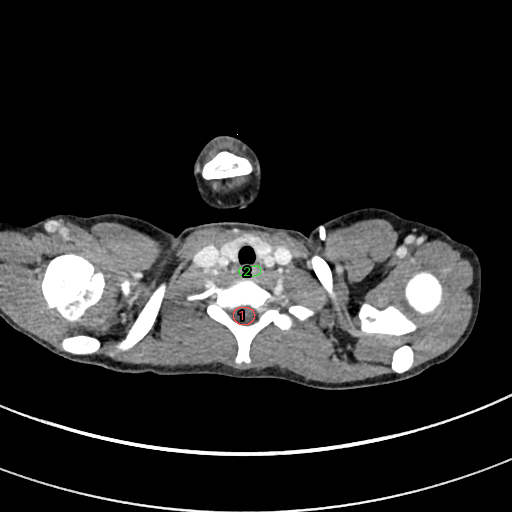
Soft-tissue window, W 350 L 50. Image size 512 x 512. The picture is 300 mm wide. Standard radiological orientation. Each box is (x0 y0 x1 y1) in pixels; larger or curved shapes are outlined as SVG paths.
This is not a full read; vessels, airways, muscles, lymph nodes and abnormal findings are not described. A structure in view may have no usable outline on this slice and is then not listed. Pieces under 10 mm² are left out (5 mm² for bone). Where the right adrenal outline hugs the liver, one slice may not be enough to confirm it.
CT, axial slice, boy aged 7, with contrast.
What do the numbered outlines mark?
1: spinal canal
2: esophagus
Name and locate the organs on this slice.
Spinal canal: outline M238 307H248L253 310L255 315L250 323L239 324L234 320L233 312Z
Esophagus: (238 265 260 276)
Bones: outline M68 254L86 260L93 267L94 274L100 273L102 275L104 283L99 299L88 306L76 319H68L55 306L50 307L42 291V282L50 262L59 256Z; outline M77 336H86L89 338H93L99 343L98 348L95 351L88 353H74L66 350L63 346L64 340L67 338Z; outline M162 286L164 287L163 296L151 327L146 334L132 346L125 349L121 348L119 346L126 339L142 310L153 294Z; (122 281 129 293); outline M244 281L253 282L270 296L256 308L248 303L233 307H223L222 309L234 322L241 326H251L257 323L268 310H276L280 314L287 316L291 323L287 329L280 328L273 321L264 326L251 340L248 353L250 360L248 362L243 360L237 362L238 344L236 337L227 326L212 318L207 312L209 306L217 304L218 295L214 292L200 299H189V297L205 292L209 289L207 285L210 283L218 289L225 290Z; outline M224 151L246 159L249 162L251 170L247 174L238 176L211 179L205 178L202 174L204 166L220 152Z; (289 306 312 319); outline M315 256L321 258L327 264L331 272V292L325 288L312 267V259Z; (319 227 325 239); outline M364 304H367L378 311H382L392 306L410 321L415 326V328L411 331L399 335L365 332L361 327L362 321L359 316Z; outline M403 346H408L411 349L413 353V360L411 365L406 370L398 372L392 368V360L394 352Z; outline M422 273L429 274L435 278L441 289L439 302L433 309L426 312H421L416 309L410 303L406 296V288L408 283L415 276Z
Skin surface: outline M224 136L235 138L249 147L260 167L256 194L233 214L242 220L308 231L348 212L375 208L431 226L467 246L479 262L481 289L475 322L460 347L443 362L403 381L361 389L325 390L266 377L114 371L62 357L1 320V222L26 225L57 215L121 214L176 232L216 220L224 214L201 195L194 167L203 148Z